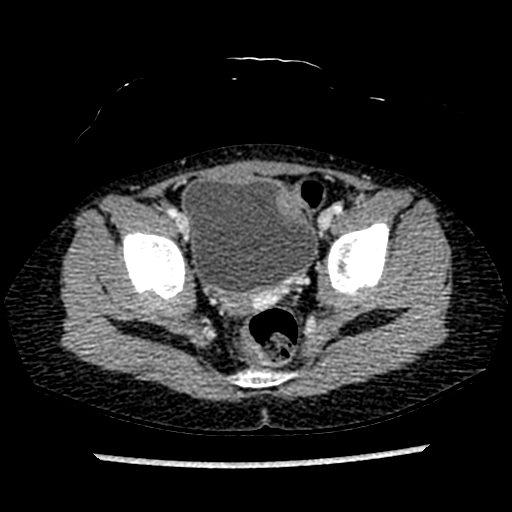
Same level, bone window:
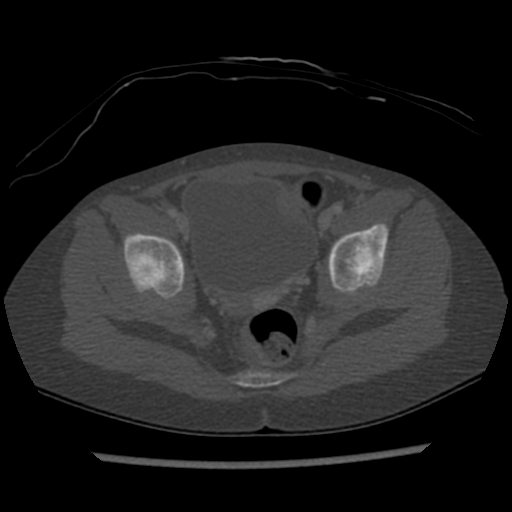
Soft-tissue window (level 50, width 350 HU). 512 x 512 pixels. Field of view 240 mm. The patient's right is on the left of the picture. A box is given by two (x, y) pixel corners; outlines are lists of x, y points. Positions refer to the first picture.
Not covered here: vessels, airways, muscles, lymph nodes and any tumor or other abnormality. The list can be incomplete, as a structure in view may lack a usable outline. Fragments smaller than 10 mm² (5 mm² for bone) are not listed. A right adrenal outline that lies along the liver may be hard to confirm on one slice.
Axial CT image, female, 5 years old, with intravenous and oral contrast.
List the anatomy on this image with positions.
[{"structure": "large intestine", "location": ["(284, 178)-(322, 212)"], "area": "2.3 cm²"},
{"structure": "urinary bladder", "location": ["outline (202, 178) (273, 180) (285, 207) (307, 221) (313, 229) (315, 248) (311, 261) (296, 274) (255, 291) (229, 292) (204, 286) (194, 265) (183, 205) (186, 189)"], "area": "26.1 cm²"},
{"structure": "rectum", "location": ["outline (276, 305) (287, 308) (295, 315) (299, 325) (297, 345) (293, 355) (283, 367) (261, 369) (242, 359) (238, 348) (238, 332) (249, 316) (259, 310)"], "area": "7.0 cm²"},
{"structure": "uterus and cervix", "location": ["outline (281, 285) (287, 286) (284, 295) (276, 303) (256, 311) (244, 314) (231, 314) (224, 311) (218, 304) (218, 301) (222, 296) (256, 292)"], "area": "2.7 cm²"},
{"structure": "bones", "location": ["outline (136, 233) (168, 239) (179, 251) (184, 264) (183, 283) (181, 290) (173, 296) (165, 298) (151, 289) (145, 289) (141, 292) (136, 290) (129, 276) (123, 252) (126, 237)", "(236, 372)-(294, 387)", "outline (377, 223) (384, 224) (388, 230) (384, 262) (377, 282) (371, 286) (364, 284) (352, 292) (340, 291) (332, 285) (328, 271) (328, 258) (333, 245) (342, 236) (367, 229)"]},
{"structure": "skin surface", "location": ["outline (252, 143) (302, 146) (356, 160) (406, 176) (441, 199) (484, 246) (505, 293) (501, 325) (484, 366) (469, 379) (398, 413) (344, 428) (307, 433) (279, 430) (185, 431) (103, 411) (56, 394) (37, 383) (19, 351) (5, 300) (14, 278) (41, 241) (79, 202) (114, 180) (204, 150)"]}]